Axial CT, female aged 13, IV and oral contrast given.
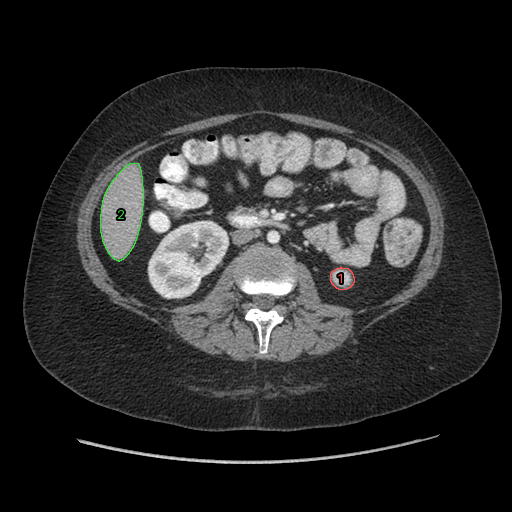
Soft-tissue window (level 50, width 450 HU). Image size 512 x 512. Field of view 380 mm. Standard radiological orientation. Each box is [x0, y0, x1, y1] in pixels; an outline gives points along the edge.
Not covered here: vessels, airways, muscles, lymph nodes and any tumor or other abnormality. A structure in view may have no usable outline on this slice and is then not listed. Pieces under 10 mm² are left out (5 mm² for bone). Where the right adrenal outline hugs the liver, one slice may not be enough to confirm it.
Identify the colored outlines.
1: left kidney
2: liver
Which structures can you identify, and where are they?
Liver: outline 129,163 138,163 141,170 142,215 133,247 123,259 118,261 108,253 102,241 100,214 102,200 108,186
Large intestine: outline 288,130 299,130 310,138 336,138 346,148 356,148 365,153 367,163 355,167 343,159 328,169 310,164 298,174 286,173 279,168 266,176 256,163 246,167 241,161 221,153 214,163 192,165 189,169 193,175 201,175 207,180 207,202 188,211 162,234 151,229 148,216 159,204 153,183 158,176 160,159 166,151 178,149 184,141 201,139 209,133 217,137 226,133 237,136 263,131 283,135; [382, 217, 422, 267]
Right kidney: outline 202,220 211,220 226,232 227,248 216,266 200,279 193,292 183,297 167,298 156,291 150,282 148,274 150,258 172,230
Small intestine: [225, 183, 234, 194]; [236, 170, 249, 187]; [262, 175, 301, 197]; outline 368,165 388,170 401,181 405,191 405,206 398,213 388,217 379,227 369,264 355,266 339,263 308,240 303,232 320,223 334,222 344,243 355,240 355,224 367,216 376,205 372,198 356,194 347,183 335,182 330,175 336,169 363,168
Duodenum: outline 239,208 248,208 259,217 283,223 287,225 289,228 261,226 250,228 236,227 228,221 227,214 230,211
Left kidney: [330, 267, 354, 289]
Bones: [242, 278, 292, 295]; outline 253,308 256,308 263,312 275,310 283,318 271,329 267,343 267,349 263,353 259,349 260,340 257,326 252,320 247,320 245,318 248,311
Skin surface: outline 215,67 320,68 355,76 397,96 443,142 467,177 481,207 501,290 497,337 489,356 472,376 402,411 345,427 305,431 200,431 141,419 97,405 70,390 40,364 26,335 24,286 38,216 58,169 91,122 125,92 174,72